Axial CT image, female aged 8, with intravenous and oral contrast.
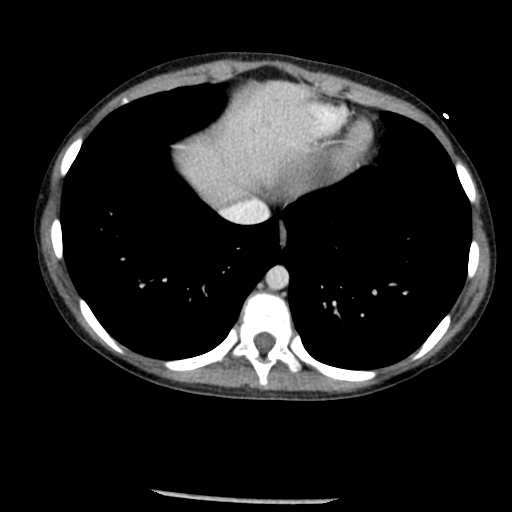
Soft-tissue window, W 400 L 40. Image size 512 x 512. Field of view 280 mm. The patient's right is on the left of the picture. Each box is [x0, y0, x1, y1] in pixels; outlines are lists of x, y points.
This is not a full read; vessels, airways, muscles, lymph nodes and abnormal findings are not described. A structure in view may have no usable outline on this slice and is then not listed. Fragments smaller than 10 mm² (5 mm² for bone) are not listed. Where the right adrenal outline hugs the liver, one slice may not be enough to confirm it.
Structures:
[{"structure": "spinal canal", "location": ["[254, 333, 274, 351]"]},
{"structure": "right lung", "location": ["outline 201,84 218,87 223,99 221,108 212,119 167,144 169,168 204,204 228,222 253,226 275,218 280,260 247,294 227,334 214,347 190,357 162,359 139,353 120,342 100,322 76,288 64,257 60,221 62,191 66,175 83,143 109,114 153,94 with a hole 151,278 154,281 143,289 137,286 138,279 147,281"]},
{"structure": "left lung", "location": ["outline 382,112 391,112 419,124 441,145 469,203 471,238 461,289 431,332 397,361 380,367 351,369 313,357 296,328 288,296 290,272 281,258 288,240 284,210 305,196 341,183 362,168 378,169 378,156 388,133 380,116 with a hole 401,285 423,299 411,294 403,296 with a hole 333,299 338,302 344,328 331,313"]},
{"structure": "esophagus", "location": ["[279, 218, 286, 249]"]},
{"structure": "liver", "location": ["outline 253,80 306,86 310,91 319,136 311,147 251,193 211,206 177,171 173,149 177,143 213,124 235,92"]},
{"structure": "skeleton", "location": ["[51, 221, 61, 257]", "[61, 140, 80, 173]", "outline 83,301 87,305 98,323 120,351 114,349 101,338 87,322 81,312 81,302", "outline 232,330 234,330 235,332 236,340 220,359 191,370 174,370 168,365 170,362 193,358 211,351 218,346", "outline 258,294 271,295 282,300 289,317 290,335 286,348 298,364 297,369 293,371 286,361 276,358 265,377 265,384 260,382 260,378 249,358 245,354 238,355 234,353 236,347 242,342 240,330 244,323 245,308 248,301 with a hole 261,331 267,331 276,338 276,343 265,361 257,358 258,351 253,343 253,337", "outline 297,336 306,352 316,361 327,366 339,369 371,372 373,375 368,379 358,381 340,380 326,375 319,368 303,360 293,351 291,345", "outline 446,317 449,319 449,323 445,332 429,350 421,356 416,357 430,335", "outline 458,165 462,166 465,169 473,184 475,196 472,200 467,195 460,181 457,171", "[468, 242, 478, 275]"]},
{"structure": "outer skin contour", "location": ["outline 212,52 285,54 359,70 407,90 443,122 471,162 483,187 493,225 496,255 495,277 487,305 466,339 447,358 405,381 357,397 321,401 233,399 188,393 142,379 103,357 69,327 45,285 34,236 36,202 54,154 72,128 96,104 130,78 170,60"]}]